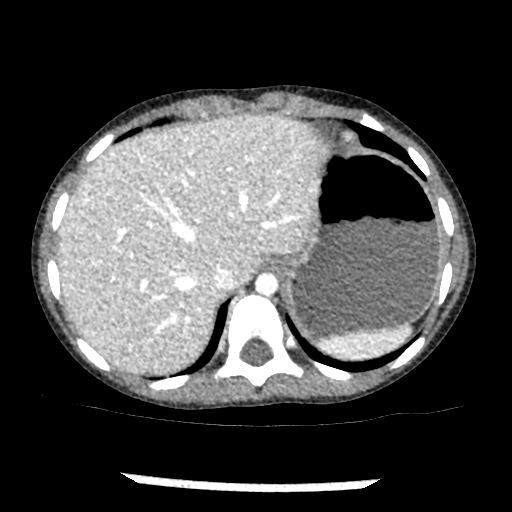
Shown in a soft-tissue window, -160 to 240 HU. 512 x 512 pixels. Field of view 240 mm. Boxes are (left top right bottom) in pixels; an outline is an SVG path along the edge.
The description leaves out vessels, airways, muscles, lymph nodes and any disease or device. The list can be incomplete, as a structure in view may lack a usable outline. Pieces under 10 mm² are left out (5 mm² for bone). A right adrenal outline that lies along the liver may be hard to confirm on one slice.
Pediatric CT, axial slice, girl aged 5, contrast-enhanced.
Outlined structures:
Spinal canal: (240 339 271 364)
Right lung: outline M222 307H224L225 310V319L223 321V326L219 334L217 344L210 357L203 364L196 366V363L202 357L210 344L216 326V321L218 319V313Z
Left lung: outline M291 325L295 329L297 334L318 352L324 356H327L340 362H364L381 358L393 352H397V354L392 359L378 367L362 371H348L345 369H341L338 367L322 363L312 358L304 350Z; outline M352 123L360 124L362 126L370 128L392 140L407 153L415 168H412L398 157L386 151L374 147H369L363 144L357 132L351 127L350 125Z
Heart: (311 121 356 145)
Esophagus: (269 258 290 275)
Liver: outline M242 115L294 120L304 124L321 143L313 177L312 225L307 242L298 251L264 253L254 274L244 283L234 284L233 273L228 269L215 273L214 284L219 291L211 329L203 348L189 364L167 373L124 369L103 357L83 338L66 302L60 274L59 243L70 201L93 164L117 144L155 130Z
Spleen: outline M410 325L412 327V332L398 346L385 353L366 359H339L328 355L317 346L318 343L340 336L391 332Z
Stomach: outline M326 146L382 154L405 167L422 185L437 214L441 259L433 297L411 322L392 330L349 333L314 342L303 332L294 315L288 285L293 261L305 251L312 238L316 170L320 153Z
Skeleton: (47 260 60 297); (51 193 68 229); (77 339 109 370); (86 134 112 161); (151 376 188 390); outline M250 295L266 298L275 308L283 331L282 345L291 361L302 370L300 376L278 372L267 377L260 385H254L243 375L215 376L228 357L230 347L228 328L233 309L232 302L237 303Z with a hole M253 335H259L265 340L274 353L271 360L259 367L243 362L238 356L243 344Z; (287 336 293 345); (315 363 350 380); (361 114 382 130); (392 338 424 367); (408 148 429 175); (438 198 454 235); (438 263 452 303)
Outer skin contour: outline M280 85L325 88L367 100L409 128L441 162L463 200L475 241L473 278L456 319L430 353L406 373L369 394L338 403L181 410L147 403L110 387L85 369L65 348L52 329L36 293L32 276V238L50 185L86 140L118 115L146 100L184 90Z